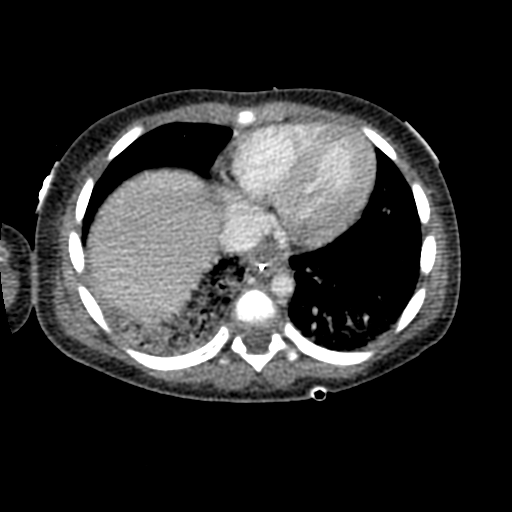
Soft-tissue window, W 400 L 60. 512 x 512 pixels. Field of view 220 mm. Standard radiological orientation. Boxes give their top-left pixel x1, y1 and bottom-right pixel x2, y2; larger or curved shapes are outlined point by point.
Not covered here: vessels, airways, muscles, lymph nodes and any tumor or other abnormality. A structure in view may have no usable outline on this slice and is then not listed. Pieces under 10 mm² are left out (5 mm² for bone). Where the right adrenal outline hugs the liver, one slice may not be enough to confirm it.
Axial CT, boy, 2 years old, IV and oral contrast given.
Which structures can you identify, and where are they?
[{"structure": "spinal canal", "location": ["x1=243 y1=328 x2=269 y2=349"]},
{"structure": "right lung", "location": ["outline [173, 123, 223, 126, 231, 131, 231, 135, 204, 173, 180, 164, 145, 167, 134, 172, 104, 197, 90, 221, 86, 223, 86, 211, 92, 192, 110, 163, 140, 137, 160, 126]", "outline [227, 269, 241, 276, 245, 285, 234, 302, 231, 320, 222, 325, 207, 342, 183, 353, 172, 355, 162, 352, 157, 345, 147, 340, 148, 335, 162, 319, 178, 312, 198, 289, 203, 278, 222, 274]"]},
{"structure": "left lung", "location": ["outline [377, 151, 393, 163, 413, 197, 420, 235, 417, 278, 405, 305, 384, 332, 355, 349, 330, 349, 307, 337, 303, 328, 290, 316, 290, 304, 298, 284, 295, 276, 304, 274, 319, 285, 325, 281, 323, 270, 312, 266, 304, 256, 324, 249, 361, 219, 376, 185]"]},
{"structure": "heart", "location": ["outline [326, 122, 341, 122, 355, 127, 372, 146, 375, 178, 362, 214, 342, 233, 318, 245, 269, 251, 240, 239, 222, 214, 214, 185, 216, 169, 227, 147, 238, 136, 261, 128]"]},
{"structure": "esophagus", "location": ["x1=252 y1=257 x2=270 y2=276"]},
{"structure": "liver", "location": ["outline [167, 168, 186, 170, 205, 183, 217, 208, 221, 241, 215, 259, 197, 281, 182, 310, 171, 320, 152, 325, 131, 318, 105, 298, 90, 274, 87, 249, 98, 211, 108, 197, 137, 174]"]},
{"structure": "bones", "location": ["x1=68 y1=232 x2=84 y2=272", "x1=75 y1=179 x2=92 y2=221", "outline [80, 286, 84, 287, 95, 300, 100, 309, 108, 330, 103, 328, 88, 312, 80, 297, 78, 289]", "outline [135, 127, 141, 129, 139, 134, 116, 155, 111, 158, 108, 158, 110, 151, 114, 145, 125, 134]", "outline [222, 327, 227, 329, 228, 336, 218, 351, 208, 359, 185, 368, 172, 370, 154, 369, 139, 362, 127, 351, 133, 350, 158, 357, 183, 355, 204, 346, 216, 335]", "x1=220 y1=358 x2=228 y2=365", "outline [275, 333, 279, 335, 285, 344, 285, 347, 279, 349, 258, 371, 239, 353, 232, 349, 233, 341, 238, 336, 245, 346, 245, 352, 247, 354, 266, 354, 269, 351, 269, 345, 272, 340, 272, 336]", "outline [251, 290, 256, 290, 267, 297, 274, 311, 271, 316, 266, 317, 262, 320, 258, 319, 253, 321, 247, 321, 238, 318, 236, 311, 237, 303, 246, 292]", "x1=238 y1=111 x2=254 y2=123", "outline [288, 323, 308, 341, 327, 350, 346, 353, 370, 352, 370, 355, 358, 363, 347, 365, 324, 362, 304, 353, 286, 335, 284, 329, 286, 324]", "x1=289 y1=352 x2=295 y2=360", "x1=364 y1=128 x2=395 y2=159", "x1=397 y1=289 x2=424 y2=330", "x1=412 y1=184 x2=429 y2=222", "x1=420 y1=236 x2=436 y2=273"]},
{"structure": "skin surface", "location": ["outline [276, 88, 326, 89, 357, 96, 406, 122, 432, 150, 453, 204, 461, 258, 456, 308, 449, 326, 435, 343, 399, 367, 340, 391, 287, 402, 216, 402, 165, 395, 111, 377, 72, 359, 36, 326, 16, 321, 8, 314, 1, 304, 1, 230, 24, 230, 32, 224, 46, 177, 88, 127, 120, 108, 167, 92]"]}]